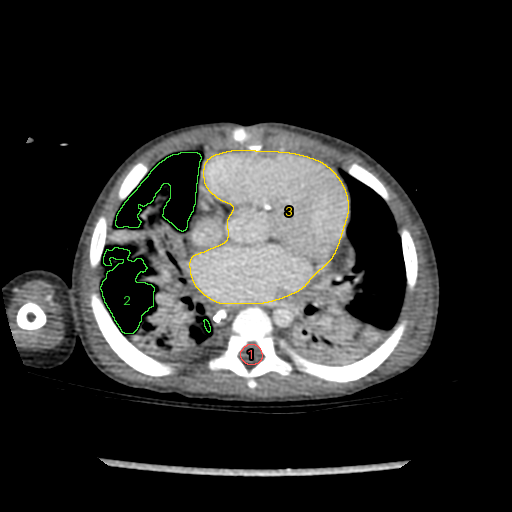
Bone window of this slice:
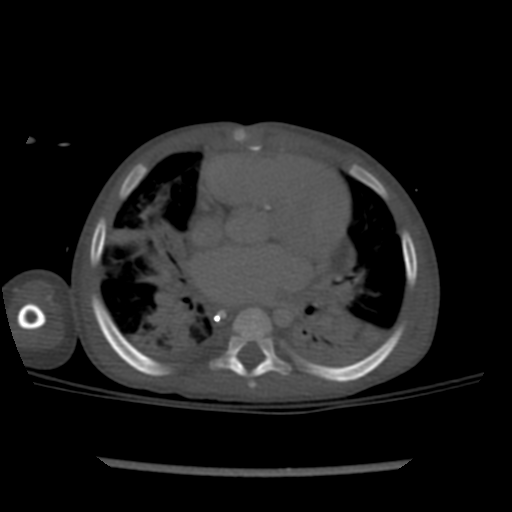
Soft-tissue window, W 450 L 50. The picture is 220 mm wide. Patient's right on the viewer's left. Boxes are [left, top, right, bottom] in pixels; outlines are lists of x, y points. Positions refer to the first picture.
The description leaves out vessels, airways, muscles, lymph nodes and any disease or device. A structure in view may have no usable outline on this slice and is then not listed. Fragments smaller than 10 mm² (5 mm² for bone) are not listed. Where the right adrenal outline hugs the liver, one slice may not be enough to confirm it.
Axial CT, male aged 2, IV and oral contrast given.
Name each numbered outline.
1: spinal canal
2: right lung
3: heart
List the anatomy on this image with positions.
Right lung: outline 114,247 129,250 130,253 127,258 129,260 141,258 147,268 145,271 141,271 135,280 151,284 154,287 153,306 141,316 141,321 133,333 121,331 104,302 100,289 107,271 123,261 111,257 109,259 111,265 103,263 106,249 111,250; outline 180,152 197,152 201,156 195,204 186,229 183,231 177,229 162,216 163,208 170,197 170,186 167,183 161,186 150,203 144,206 138,205 141,209 137,215 141,221 138,227 117,227 115,225 116,215 128,197 159,162; [203, 319, 210, 332]; about 12.5 cm² on this slice. Heart at outline 231,150 289,152 313,158 329,167 345,189 348,213 335,253 305,286 282,298 263,303 219,303 204,295 192,280 191,257 223,243 228,236 227,219 233,207 208,190 203,169 211,156; about 33.6 cm² on this slice. Esophagus at [212, 308, 229, 323]. Spinal canal at [240, 344, 262, 364]. Left lung at outline 345,176 371,189 385,203 401,243 405,286 399,312 389,328 364,321 348,308 364,291 362,284 366,273 363,269 354,268 357,253 348,236 352,196; about 11.2 cm² on this slice. The skeleton is at [17, 302, 46, 330]; [90, 218, 106, 265]; outline 93,295 95,295 99,300 118,331 139,351 160,364 167,366 170,369 169,373 158,376 145,374 125,362 112,349 99,328 94,315 91,305; [119, 164, 145, 198]; outline 255,307 259,308 269,319 271,329 266,336 272,339 273,350 276,356 290,366 289,372 286,375 282,375 276,371 269,371 258,376 246,377 226,368 212,369 210,362 223,356 228,349 230,338 238,334 233,329 236,317 242,311 with a hole 249,341 254,341 264,355 264,358 249,371 237,357 238,352; [234, 130, 245, 140]; [249, 381, 255, 387]; outline 401,325 403,325 403,330 400,338 388,356 377,367 355,380 337,382 309,373 302,369 304,367 296,362 291,353 292,352 301,358 316,364 326,366 347,365 359,361 375,351; outline 354,164 370,173 380,182 387,192 386,198 372,187 350,173 349,170; [402, 231, 417, 286]. The outer skin contour is at outline 216,122 240,125 275,122 332,136 372,158 407,195 431,243 439,284 437,317 431,340 425,352 408,369 355,399 199,400 175,392 161,393 112,381 89,359 79,341 70,356 53,367 38,367 24,358 1,304 1,291 15,278 28,272 53,272 68,283 86,221 114,173 149,142 182,128.